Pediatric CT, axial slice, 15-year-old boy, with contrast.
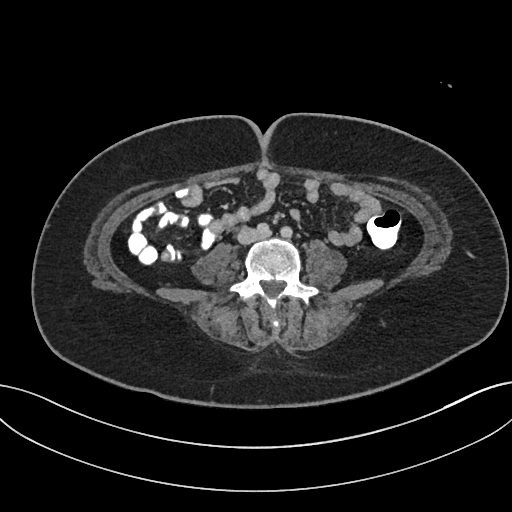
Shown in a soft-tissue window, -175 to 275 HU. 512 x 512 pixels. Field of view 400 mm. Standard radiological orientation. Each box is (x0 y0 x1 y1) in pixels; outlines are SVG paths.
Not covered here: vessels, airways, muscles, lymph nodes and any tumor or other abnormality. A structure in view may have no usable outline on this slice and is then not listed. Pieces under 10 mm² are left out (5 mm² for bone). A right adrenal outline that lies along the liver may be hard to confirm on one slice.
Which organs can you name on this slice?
Small intestine and large intestine.
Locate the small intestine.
Outline M158 201H162L169 212L189 216L186 229L174 224H167L161 229L157 228L163 215L160 213L148 217L141 222V233L147 243L152 245L159 252L170 243L174 249L180 250L183 256L179 262L171 263L157 258L150 264H144L139 260L136 254L132 253L127 241L132 233L133 220L136 215Z; outline M224 178H238L239 181L238 183H224L210 188L205 187L202 190L203 198L197 206H184L174 194L178 190L192 184L201 185L206 182Z; outline M262 168H267L271 172L280 175L279 182L273 190L274 202L271 207L258 215H253L244 222L222 231L207 249H203L200 246L203 228L197 221L199 214L208 213L215 219H219L226 212H236L241 206L252 208L264 197L266 193L263 181L256 177V172Z; (289 209 299 220); (303 179 319 203); outline M334 182L350 185L373 196L379 201L381 206V213L373 214L365 222L358 224L362 236L361 240L351 246L346 244L334 245L328 237V232L335 230L338 232L347 233L355 221V213L361 206L357 202L350 200L348 195L333 193L330 189V186Z.
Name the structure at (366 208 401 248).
Large intestine.
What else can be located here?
Bones: outline M273 239L285 241L296 249L300 266L299 282L304 286L314 287L317 290L315 294L308 297L307 302L301 297L288 294L283 293L279 296L287 285L282 279H261L259 284L263 295L255 293L244 297L237 291L230 289L233 285L247 278L248 272L245 262L250 249L258 242Z; (268 299 275 307)
Skin surface: outline M299 112L352 116L391 126L436 146L470 175L497 219L510 259V291L501 316L489 335L447 363L395 387L347 401L292 409H226L170 401L103 381L61 360L46 343L36 322L32 305V270L48 215L72 178L108 147L161 124L200 116L234 115L264 128L283 116Z